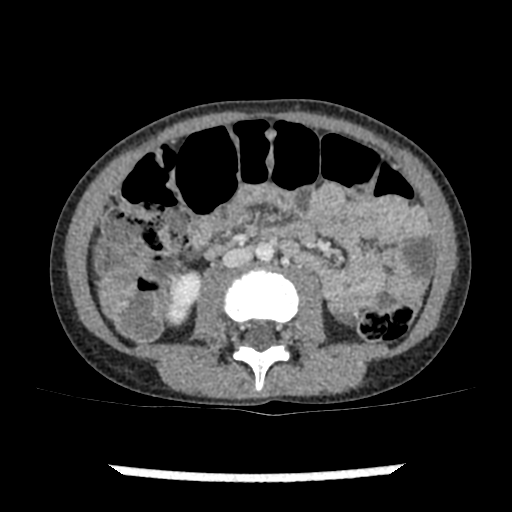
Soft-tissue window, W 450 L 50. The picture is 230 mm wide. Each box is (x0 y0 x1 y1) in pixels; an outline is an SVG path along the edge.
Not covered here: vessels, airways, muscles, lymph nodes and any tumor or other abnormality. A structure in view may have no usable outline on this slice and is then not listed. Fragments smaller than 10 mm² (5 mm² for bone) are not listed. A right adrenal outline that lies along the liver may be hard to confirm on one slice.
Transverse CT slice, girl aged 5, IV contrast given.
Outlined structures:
Vertebral canal at outline M257 324H262L269 327L273 333V343L264 351H257L251 348L246 341L247 331L252 326Z. Small bowel: outline M256 118L285 119L342 134L382 153L406 178L425 208L434 237L431 279L417 311L411 303L400 302L382 310L364 307L354 326L338 320L326 307L320 278L287 256L276 238L266 240L260 237L264 227L285 224L292 218L272 203L249 206L250 222L222 231L202 253L193 244V210L182 199L175 181L178 148L187 136L198 130Z with a hole M309 234L327 236L344 248L351 265L343 274L329 272L322 266L319 256L300 249L297 241Z with a hole M365 237H374L379 243H391L395 247L382 254L367 253L358 245Z; area 63.2 cm². Large bowel at outline M162 142L175 151L173 181L182 202L191 211L189 237L199 255L188 261L169 285L164 328L160 336L150 343H137L122 335L102 314L95 290L93 256L102 218L120 183L141 155Z; outline M400 304H408L414 309L413 322L407 335L387 343H372L365 341L360 337L357 326L364 310L372 308L384 312Z; area 31.2 cm². Right kidney at outline M191 270L198 272L201 277L199 291L193 307L188 317L182 324L179 326L170 325L167 321V310L172 284L182 274Z; area 2.7 cm². Bone: outline M262 270L281 274L293 285L298 297L297 311L284 322L267 318H250L243 321L233 319L224 308L228 289L235 280L240 279L243 275L251 271Z; outline M280 345L283 346L284 350L288 353V358L286 360H276L267 368L263 378V384L261 388L257 390L255 385L256 377L252 367L243 360L235 359L233 356L234 353L241 346L250 347L258 352H263L272 346Z. Body surface (skin): outline M281 99L320 100L363 113L411 140L443 173L463 213L471 256L465 302L447 340L433 359L406 382L378 395L343 403H272L214 408L151 397L105 377L82 357L66 334L50 285L54 231L73 189L109 149L160 118L209 103Z.